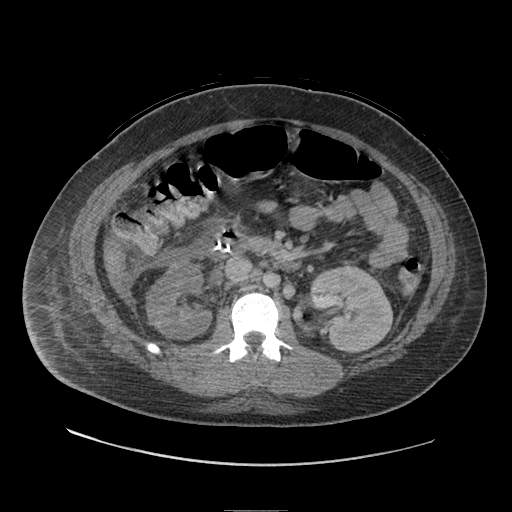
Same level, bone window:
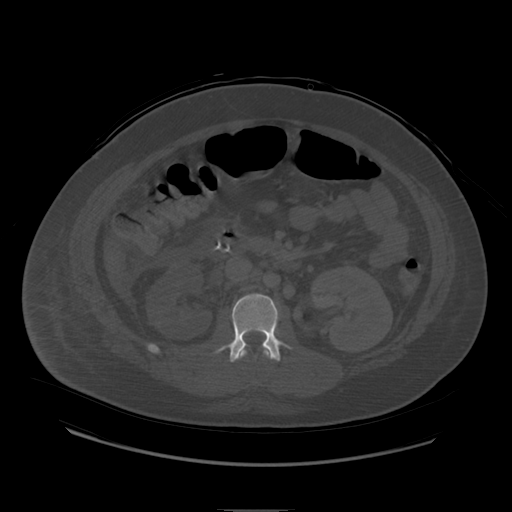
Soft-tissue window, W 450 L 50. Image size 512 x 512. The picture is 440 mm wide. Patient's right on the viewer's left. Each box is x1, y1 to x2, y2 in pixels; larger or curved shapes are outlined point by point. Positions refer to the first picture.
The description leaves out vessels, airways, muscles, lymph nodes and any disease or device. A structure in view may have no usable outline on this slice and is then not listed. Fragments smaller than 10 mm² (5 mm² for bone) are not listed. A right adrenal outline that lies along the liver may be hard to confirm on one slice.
Axial CT, male aged 15, with intravenous and oral contrast.
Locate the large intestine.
Outline [256, 123, 281, 123, 316, 130, 370, 155, 381, 165, 383, 173, 372, 181, 332, 184, 312, 179, 280, 164, 255, 181, 226, 179, 222, 183, 223, 190, 207, 209, 183, 225, 163, 231, 153, 252, 146, 253, 112, 231, 112, 213, 180, 154, 214, 134]; x1=397 y1=254 x2=422 y2=297.
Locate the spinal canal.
At x1=245 y1=331 x2=263 y2=345.
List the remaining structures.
- Liver: x1=103 y1=238 x2=125 y2=289
- Right kidney: outline [183, 260, 194, 264, 202, 274, 202, 293, 200, 295, 188, 293, 185, 301, 212, 313, 208, 327, 188, 340, 172, 339, 158, 332, 150, 323, 145, 310, 150, 287, 172, 265]
- Duodenum: x1=203 y1=219 x2=247 y2=259; x1=272 y1=260 x2=302 y2=273
- Pancreas: x1=248 y1=235 x2=273 y2=252
- Small intestine: x1=254 y1=198 x2=277 y2=214; outline [376, 180, 381, 180, 396, 199, 399, 205, 397, 219, 408, 231, 407, 255, 393, 265, 380, 269, 369, 265, 368, 255, 382, 236, 368, 229, 360, 215, 338, 222, 324, 220, 309, 231, 297, 229, 289, 224, 288, 210, 292, 206, 310, 204, 324, 207, 331, 203, 337, 194, 348, 196, 356, 187, 370, 190]
- Left kidney: outline [339, 266, 355, 266, 374, 277, 383, 289, 393, 312, 387, 333, 375, 344, 357, 351, 338, 349, 324, 333, 323, 325, 342, 309, 336, 306, 319, 309, 311, 298, 311, 285, 315, 277, 325, 270]
- Skeleton: x1=148 y1=344 x2=158 y2=352; outline [252, 293, 268, 296, 278, 310, 274, 335, 290, 347, 279, 346, 279, 360, 270, 359, 263, 352, 264, 349, 261, 345, 265, 336, 256, 330, 248, 331, 243, 336, 246, 343, 244, 348, 246, 353, 240, 358, 230, 361, 230, 349, 228, 347, 216, 352, 217, 349, 227, 345, 234, 338, 231, 318, 234, 304, 241, 297]
- Outer skin contour: outline [256, 82, 311, 88, 362, 100, 397, 119, 438, 157, 467, 203, 485, 260, 485, 309, 469, 350, 431, 388, 397, 409, 372, 417, 309, 427, 240, 427, 170, 421, 129, 411, 61, 382, 37, 356, 28, 337, 22, 311, 22, 283, 28, 253, 50, 206, 71, 176, 139, 116, 169, 100, 198, 90]